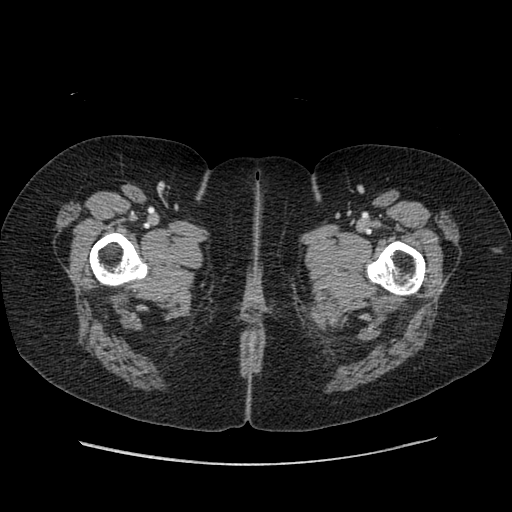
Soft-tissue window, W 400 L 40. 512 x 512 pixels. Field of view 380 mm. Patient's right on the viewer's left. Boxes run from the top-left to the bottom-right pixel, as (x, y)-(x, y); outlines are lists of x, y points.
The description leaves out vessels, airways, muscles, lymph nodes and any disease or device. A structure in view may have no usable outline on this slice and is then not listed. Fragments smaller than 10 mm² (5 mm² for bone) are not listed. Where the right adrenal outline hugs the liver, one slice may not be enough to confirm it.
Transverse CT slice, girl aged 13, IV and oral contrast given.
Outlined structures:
| Structure | Location |
|---|---|
| Right proximal femur | (90, 233)-(146, 285) |
| Left proximal femur | (367, 241)-(424, 295) |
| Outer skin contour | outline (113, 135) (146, 136) (178, 142) (210, 164) (238, 157) (277, 156) (309, 167) (337, 150) (366, 144) (414, 148) (454, 162) (485, 189) (510, 229) (510, 292) (489, 357) (472, 372) (419, 399) (364, 419) (311, 431) (265, 431) (249, 426) (224, 431) (192, 431) (154, 425) (102, 409) (60, 389) (24, 359) (14, 338) (1, 292) (1, 225) (24, 186) (47, 162) (75, 144) |